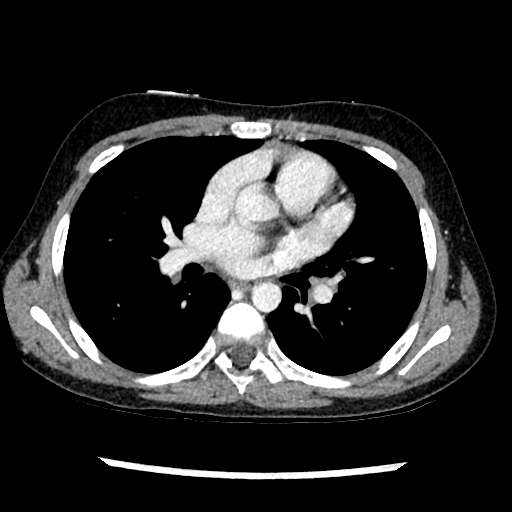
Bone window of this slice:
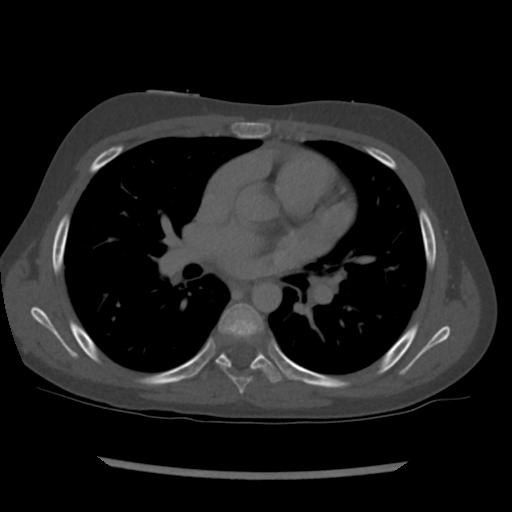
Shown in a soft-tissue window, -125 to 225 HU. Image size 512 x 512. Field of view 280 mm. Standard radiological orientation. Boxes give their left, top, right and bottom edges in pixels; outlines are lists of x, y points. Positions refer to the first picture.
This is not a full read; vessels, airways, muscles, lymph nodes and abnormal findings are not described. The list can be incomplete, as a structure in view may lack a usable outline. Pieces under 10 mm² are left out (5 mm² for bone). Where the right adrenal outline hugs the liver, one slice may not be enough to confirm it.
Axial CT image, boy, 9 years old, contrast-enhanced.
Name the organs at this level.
Spinal canal, right lung, left lung, heart, thymus and esophagus.
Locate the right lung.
Outline (201, 136) (258, 140) (260, 145) (228, 159) (210, 175) (195, 214) (181, 226) (180, 231) (174, 230) (164, 212) (157, 211) (163, 233) (160, 241) (166, 249) (158, 257) (150, 257) (157, 264) (159, 276) (168, 279) (172, 286) (180, 283) (185, 286) (189, 280) (182, 274) (184, 269) (189, 264) (197, 265) (201, 269) (198, 277) (212, 274) (218, 278) (227, 287) (229, 300) (203, 344) (188, 359) (162, 371) (138, 371) (111, 359) (96, 344) (74, 310) (64, 276) (70, 221) (94, 175) (121, 154) (159, 138) with a hole (185, 297) (188, 304) (181, 310) (179, 303).
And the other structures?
- Spinal canal: left=230, top=342, right=253, bottom=366
- Left lung: outline (315, 140) (344, 144) (392, 170) (413, 203) (423, 243) (425, 278) (419, 302) (407, 324) (381, 356) (350, 373) (321, 373) (297, 363) (282, 350) (268, 322) (270, 314) (282, 303) (283, 290) (292, 288) (297, 293) (297, 300) (291, 310) (305, 317) (324, 342) (324, 336) (314, 322) (313, 308) (329, 304) (340, 290) (340, 283) (348, 276) (343, 265) (322, 275) (310, 270) (305, 278) (308, 285) (304, 291) (284, 279) (293, 274) (303, 274) (307, 266) (331, 252) (353, 226) (358, 213) (356, 190) (334, 161) (307, 145) with a hole (351, 249) (354, 255) (374, 255) (376, 260) (371, 264) (342, 264)
- Heart: outline (270, 144) (284, 146) (291, 151) (308, 150) (327, 161) (347, 186) (354, 213) (342, 235) (306, 264) (257, 279) (242, 279) (190, 250) (182, 232) (195, 220) (214, 174) (228, 162)
- Thymus: left=263, top=138, right=292, bottom=149
- Esophagus: left=229, top=280, right=251, bottom=292
- Bones: outline (33, 306) (37, 306) (44, 311) (62, 339) (77, 354) (77, 357) (71, 356) (52, 332) (32, 317) (30, 310); outline (66, 214) (68, 217) (68, 225) (62, 262) (59, 271) (55, 273) (51, 260) (53, 238) (60, 220); outline (70, 320) (78, 325) (92, 341) (95, 346) (99, 362) (93, 360) (80, 347) (70, 329); outline (120, 145) (122, 146) (122, 149) (117, 155) (95, 171) (91, 172) (89, 170) (92, 162) (102, 152) (111, 147); outline (210, 340) (212, 340) (215, 344) (211, 356) (199, 371) (193, 376) (181, 379) (177, 382) (159, 385) (149, 385) (139, 381) (140, 379) (167, 372) (172, 368) (179, 367) (185, 364); outline (221, 353) (224, 353) (231, 362) (231, 366) (226, 368) (226, 371) (229, 374) (237, 377) (250, 376) (252, 378) (245, 385) (242, 393) (240, 393) (238, 387) (223, 369) (216, 363) (215, 360); left=218, top=303, right=263, bottom=338; left=232, top=122, right=270, bottom=137; outline (258, 352) (261, 352) (271, 362) (275, 370) (281, 376) (280, 380) (272, 382) (260, 368) (250, 368) (250, 364) (256, 357); outline (272, 339) (279, 350) (295, 364) (317, 374) (328, 376) (349, 383) (343, 387) (328, 388) (307, 384) (298, 379) (289, 379) (281, 371) (268, 352) (268, 347); left=365, top=147, right=396, bottom=169; outline (416, 323) (416, 334) (403, 355) (390, 368) (382, 373) (377, 373) (380, 368) (382, 359) (386, 353); outline (445, 325) (449, 326) (450, 328) (450, 333) (448, 337) (442, 342) (426, 350) (405, 373) (400, 374) (399, 372) (411, 361) (431, 337) (442, 326); left=420, top=209, right=436, bottom=268
- Skin surface: outline (152, 90) (190, 93) (246, 104) (358, 102) (388, 108) (417, 124) (436, 145) (449, 168) (493, 285) (495, 324) (490, 341) (477, 362) (445, 389) (400, 409) (357, 417) (298, 419) (233, 418) (122, 409) (66, 391) (35, 372) (18, 349) (1, 300) (1, 250) (27, 215) (54, 155) (76, 123) (106, 100)